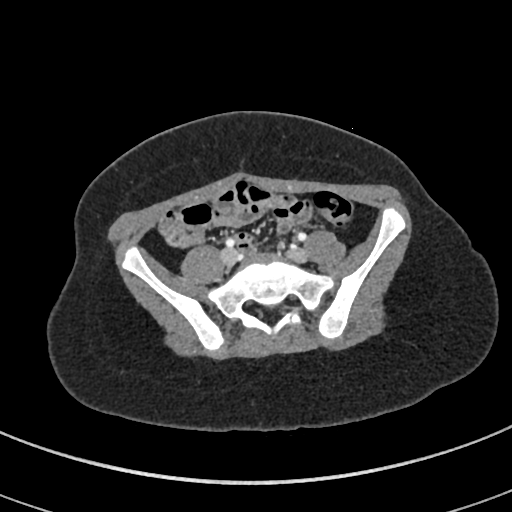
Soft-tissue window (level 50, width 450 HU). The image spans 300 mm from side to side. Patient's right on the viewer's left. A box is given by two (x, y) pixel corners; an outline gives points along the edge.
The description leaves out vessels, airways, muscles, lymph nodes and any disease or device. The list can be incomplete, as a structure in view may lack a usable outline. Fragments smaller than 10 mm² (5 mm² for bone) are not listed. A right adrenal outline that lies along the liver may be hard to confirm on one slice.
Axial CT image, female aged 6, with contrast.
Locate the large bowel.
Outline (169, 208) (173, 208) (177, 211) (182, 225) (188, 232) (201, 232) (205, 236) (206, 242) (204, 244) (192, 245) (185, 249) (178, 249) (169, 245) (157, 230) (157, 224) (160, 216); outline (320, 190) (331, 190) (345, 197) (351, 202) (353, 205) (353, 214) (350, 222) (347, 225) (339, 227) (333, 224) (316, 209) (312, 202) (312, 196) (317, 191); area 7.7 cm².
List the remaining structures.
- Small bowel: outline (239, 179) (247, 180) (272, 192) (308, 199) (313, 207) (311, 218) (305, 223) (295, 225) (283, 235) (276, 233) (277, 224) (270, 209) (258, 219) (240, 227) (219, 225) (206, 231) (198, 229) (190, 231) (185, 227) (179, 210) (181, 206) (206, 202); outline (240, 231) (246, 231) (254, 238) (257, 248) (255, 252) (245, 255) (238, 249) (237, 243) (233, 235) (236, 232); area 16.3 cm²
- Bone: outline (133, 247) (137, 249) (151, 272) (164, 285) (175, 292) (197, 301) (204, 313) (217, 326) (221, 334) (223, 341) (218, 348) (211, 350) (205, 347) (193, 326) (177, 308) (146, 281) (122, 266) (126, 252); outline (274, 262) (297, 268) (308, 274) (327, 276) (331, 278) (333, 285) (321, 294) (319, 302) (312, 309) (308, 309) (294, 293) (288, 293) (280, 301) (269, 304) (251, 298) (246, 299) (241, 304) (241, 310) (268, 326) (270, 333) (244, 325) (239, 317) (227, 316) (209, 298) (211, 291) (224, 285) (244, 268) (255, 264) (266, 266); (274, 311)-(299, 332); outline (388, 208) (395, 210) (402, 217) (405, 225) (384, 248) (364, 277) (351, 303) (347, 320) (341, 333) (332, 338) (326, 337) (319, 330) (320, 320) (334, 300) (342, 279) (360, 267) (372, 252) (380, 232) (383, 213)
- Body surface (skin): outline (241, 110) (289, 113) (331, 124) (379, 144) (410, 168) (432, 198) (468, 235) (487, 262) (495, 282) (499, 309) (497, 330) (488, 353) (476, 368) (399, 411) (345, 425) (291, 431) (209, 432) (159, 427) (101, 413) (87, 407) (67, 391) (52, 367) (46, 329) (50, 311) (72, 266) (74, 217) (83, 193) (113, 161) (147, 138) (185, 122)